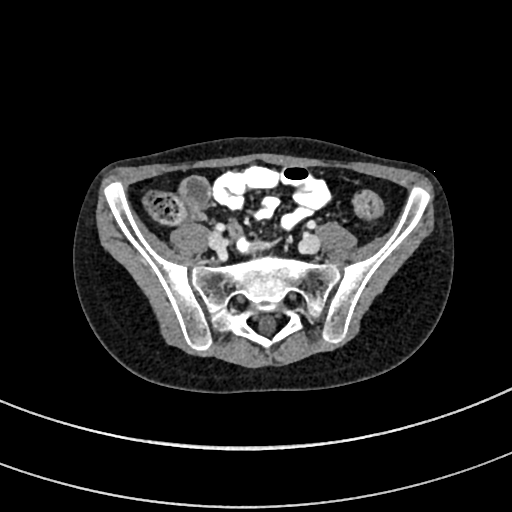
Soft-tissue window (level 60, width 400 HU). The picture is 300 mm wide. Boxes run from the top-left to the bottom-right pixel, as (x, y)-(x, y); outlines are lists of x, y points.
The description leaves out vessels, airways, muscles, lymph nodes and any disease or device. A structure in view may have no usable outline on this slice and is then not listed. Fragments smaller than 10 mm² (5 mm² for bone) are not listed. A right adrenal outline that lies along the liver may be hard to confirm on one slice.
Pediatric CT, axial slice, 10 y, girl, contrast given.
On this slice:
Large intestine at (141, 189)-(192, 225); (353, 189)-(384, 220). Small intestine at outline (252, 165) (270, 168) (278, 173) (284, 166) (304, 166) (315, 179) (324, 180) (331, 200) (313, 215) (304, 217) (291, 229) (285, 230) (281, 226) (280, 218) (297, 206) (291, 196) (295, 188) (278, 182) (270, 189) (256, 188) (246, 191) (243, 194) (243, 205) (238, 210) (230, 210) (211, 199) (203, 209) (207, 218) (201, 221) (193, 219) (191, 206) (178, 192) (178, 186) (185, 177) (199, 175) (212, 186) (225, 172) (242, 173); outline (229, 222) (238, 223) (241, 226) (245, 237) (252, 242) (270, 242) (279, 236) (281, 236) (282, 238) (275, 245) (263, 251) (242, 255) (233, 243) (228, 233) (227, 225); outline (265, 196) (275, 196) (281, 201) (271, 217) (257, 220) (246, 213) (246, 209) (257, 211) (260, 207) (262, 199). The skeleton is at outline (115, 182) (121, 185) (131, 215) (149, 246) (165, 260) (186, 268) (193, 296) (209, 330) (210, 343) (207, 348) (196, 349) (186, 340) (172, 304) (157, 275) (117, 222) (104, 192) (107, 186); outline (415, 188) (424, 190) (429, 196) (419, 220) (370, 276) (355, 303) (347, 329) (338, 341) (330, 341) (323, 335) (330, 305) (340, 285) (338, 280) (327, 292) (323, 306) (306, 326) (267, 346) (236, 334) (221, 317) (215, 318) (192, 282) (192, 271) (196, 266) (219, 268) (261, 258) (332, 264) (341, 277) (348, 266) (370, 258) (384, 246) (396, 230) with a hole (291, 289) (299, 291) (306, 299) (308, 308) (300, 316) (281, 303) with a hole (234, 293) (242, 293) (255, 305) (237, 316) (227, 313) (225, 304) with a hole (268, 309) (290, 317) (270, 340) (254, 332) (245, 321) (249, 316) (256, 317). Outer skin contour: outline (238, 136) (299, 136) (323, 140) (366, 154) (414, 164) (424, 168) (439, 183) (447, 200) (453, 228) (451, 286) (441, 316) (429, 336) (396, 367) (370, 379) (316, 391) (198, 393) (163, 387) (135, 375) (94, 334) (78, 298) (72, 267) (76, 224) (92, 181) (107, 166) (120, 160).